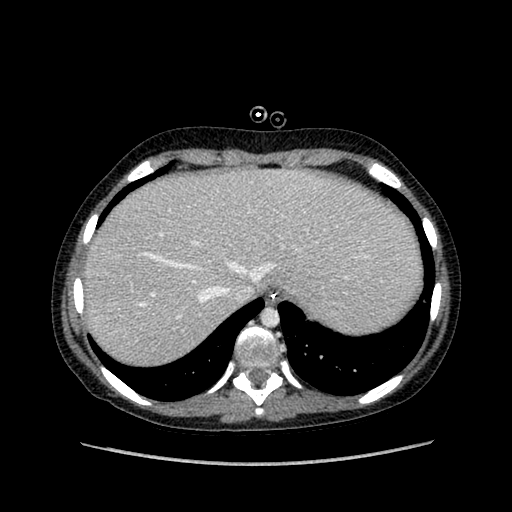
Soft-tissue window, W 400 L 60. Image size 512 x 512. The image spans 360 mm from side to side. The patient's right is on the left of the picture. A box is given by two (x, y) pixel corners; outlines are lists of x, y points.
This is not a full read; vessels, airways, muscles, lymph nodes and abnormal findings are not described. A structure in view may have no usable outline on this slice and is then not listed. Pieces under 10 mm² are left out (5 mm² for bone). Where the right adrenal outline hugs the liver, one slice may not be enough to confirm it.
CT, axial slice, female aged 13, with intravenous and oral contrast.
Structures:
Liver: outline (252, 169) (286, 169) (331, 178) (361, 188) (392, 207) (413, 233) (420, 256) (419, 288) (409, 310) (379, 331) (348, 333) (312, 316) (282, 287) (267, 285) (176, 359) (158, 365) (137, 366) (111, 356) (89, 329) (84, 297) (90, 249) (107, 216) (128, 195) (159, 179). Right lung at outline (259, 298) (263, 306) (235, 337) (230, 358) (221, 375) (205, 389) (183, 399) (163, 401) (137, 392) (108, 369) (94, 350) (96, 346) (125, 366) (164, 366) (190, 353) (231, 315); outline (137, 180) (142, 180) (143, 182) (129, 191) (115, 204) (111, 204) (114, 197) (123, 188). Spinal canal: (248, 368)-(267, 384). Esophagus: (265, 289)-(281, 303). Left lung at outline (283, 302) (298, 308) (305, 323) (317, 324) (343, 338) (361, 339) (381, 334) (400, 323) (418, 303) (429, 306) (429, 317) (419, 347) (400, 370) (369, 389) (338, 395) (305, 380) (290, 363) (286, 342) (289, 336) (282, 330) (278, 310); outline (386, 187) (392, 188) (398, 192) (409, 203) (417, 214) (419, 221) (421, 223) (421, 227) (431, 250) (431, 257) (433, 260) (433, 287) (431, 289) (431, 294) (427, 297) (423, 295) (425, 285) (425, 268) (424, 260) (422, 257) (420, 238) (412, 220) (386, 193). Skeleton at (73, 278)-(83, 312); outline (94, 215) (97, 216) (94, 231) (89, 240) (85, 242) (83, 240) (83, 233) (88, 221); outline (103, 368) (124, 383) (140, 398) (149, 403) (146, 405) (140, 404) (119, 392) (106, 379) (102, 372); outline (146, 161) (149, 162) (149, 165) (153, 170) (141, 177) (129, 180) (128, 176) (138, 166); outline (230, 363) (233, 365) (233, 368) (227, 379) (221, 386) (211, 392) (210, 390) (226, 373); outline (241, 373) (246, 375) (250, 382) (250, 386) (253, 389) (263, 389) (266, 386) (266, 381) (273, 373) (277, 374) (282, 379) (282, 382) (279, 386) (272, 390) (258, 405) (243, 390) (237, 388) (234, 385) (234, 378); outline (252, 326) (267, 330) (272, 336) (267, 337) (265, 339) (257, 335) (248, 336) (239, 342) (238, 340) (240, 334) (245, 329); (256, 408)-(262, 415); outline (284, 361) (287, 364) (289, 373) (299, 384) (299, 387) (290, 382) (283, 372) (281, 362); outline (398, 376) (401, 377) (399, 383) (393, 389) (381, 397) (367, 403) (362, 403) (360, 401) (360, 399) (369, 391); outline (375, 163) (392, 173) (397, 178) (400, 185) (398, 187) (394, 187) (371, 174) (369, 171); outline (424, 218) (426, 218) (431, 223) (435, 231) (435, 246) (433, 246) (430, 243) (424, 230); (430, 283)-(441, 319). Outer skin contour at outline (189, 126) (252, 127) (256, 131) (292, 128) (350, 130) (387, 148) (427, 191) (439, 208) (455, 246) (461, 296) (449, 347) (430, 379) (414, 395) (379, 413) (342, 423) (282, 431) (209, 432) (175, 429) (144, 421) (98, 399) (85, 388) (62, 357) (52, 325) (52, 280) (60, 246) (83, 201) (129, 151) (156, 134).